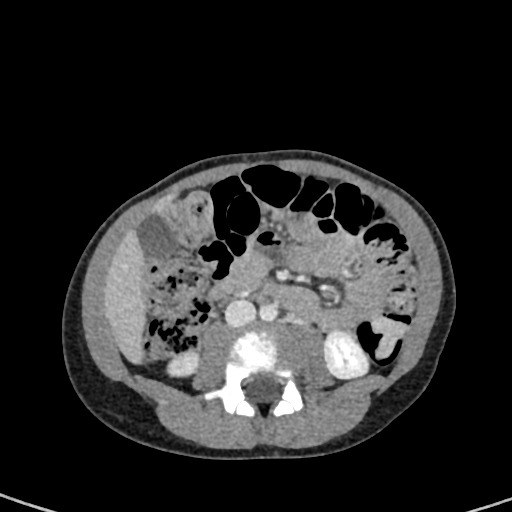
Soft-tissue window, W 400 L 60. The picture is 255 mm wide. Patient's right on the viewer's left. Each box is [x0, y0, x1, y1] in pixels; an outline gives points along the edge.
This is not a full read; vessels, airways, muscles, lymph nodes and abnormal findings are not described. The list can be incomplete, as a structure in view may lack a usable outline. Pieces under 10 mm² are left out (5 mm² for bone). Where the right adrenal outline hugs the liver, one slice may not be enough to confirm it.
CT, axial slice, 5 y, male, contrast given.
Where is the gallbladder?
At [136, 215, 173, 257].
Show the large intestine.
Outline 194,191 206,192 211,200 210,217 215,237 201,243 195,255 208,266 214,281 209,294 218,318 203,330 201,351 189,351 146,363 142,339 146,324 146,260 164,258 172,252 174,236 162,212 168,203 180,201; [304, 175, 315, 181]; outline 376,221 392,221 407,236 415,257 419,288 415,319 404,336 398,357 384,368 376,367 369,361 356,337 357,324 365,319 377,318 387,298 387,271 373,263 358,244 361,233.
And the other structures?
- Liver: outline 130,229 134,232 135,241 143,257 144,322 140,336 142,361 139,363 130,362 119,348 110,328 106,309 108,275 118,246; [152, 195, 172, 213]
- Duodenum: [221, 296, 231, 305]
- Small intestine: outline 260,164 275,164 301,174 304,183 318,178 328,183 354,183 387,210 388,217 370,222 356,238 360,252 387,275 379,314 358,319 353,325 353,334 339,328 325,332 294,311 283,312 274,301 258,303 246,290 227,293 218,301 213,298 211,291 216,281 210,266 197,255 201,245 217,238 209,187 with a hole 262,215 284,222 289,233 302,245 289,246 271,229 260,229 with a hole 355,253 363,262 364,273 356,279 344,278 339,274 339,264 with a hole 275,265 286,265 292,271 339,280 345,288 343,306 338,309 321,308 320,299 312,291 267,280 266,273
- Right kidney: [166, 353, 198, 377]
- Left kidney: [323, 330, 367, 379]
- Bones: outline 249,333 256,334 273,346 274,361 269,368 260,368 241,380 240,387 244,399 253,410 252,414 243,415 228,411 220,397 207,396 212,392 220,390 225,385 227,366 230,363 240,361 234,352 234,346 240,338; [275, 381, 301, 415]; [282, 372, 289, 376]
- Skin surface: outline 282,150 322,152 359,166 406,191 433,219 451,262 455,309 429,383 417,399 382,430 347,449 320,456 207,459 155,449 120,435 83,404 72,386 64,362 61,338 64,301 82,252 112,212 172,172 215,156